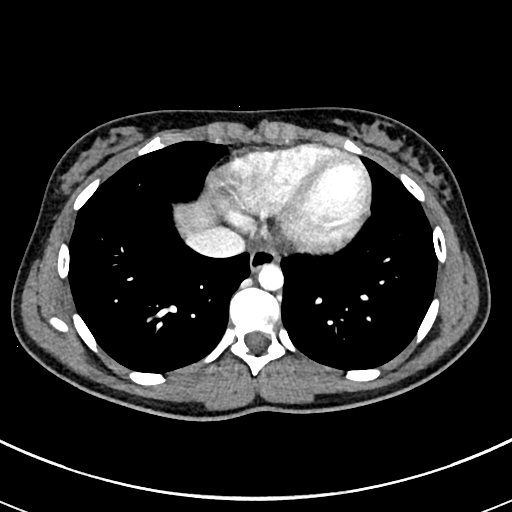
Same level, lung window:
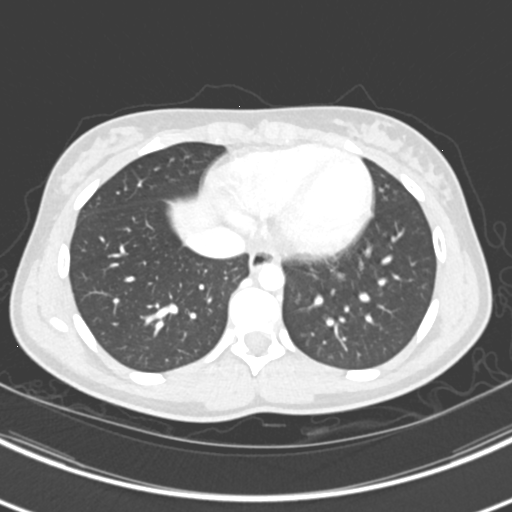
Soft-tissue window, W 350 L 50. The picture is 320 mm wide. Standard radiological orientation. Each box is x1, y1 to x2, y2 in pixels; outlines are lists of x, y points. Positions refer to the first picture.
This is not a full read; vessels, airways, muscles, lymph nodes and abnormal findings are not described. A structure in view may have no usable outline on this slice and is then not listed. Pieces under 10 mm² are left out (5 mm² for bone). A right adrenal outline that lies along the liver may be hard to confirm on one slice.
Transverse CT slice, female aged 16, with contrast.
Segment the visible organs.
Right breast at outline [117, 125, 138, 126, 145, 132, 145, 138, 105, 158, 68, 196, 62, 199, 54, 199, 52, 197, 54, 185, 73, 159, 97, 135]. The right lung is at outline [181, 142, 219, 144, 226, 151, 207, 169, 195, 196, 168, 202, 171, 225, 183, 244, 194, 252, 208, 258, 233, 258, 240, 264, 246, 264, 249, 273, 230, 295, 225, 328, 209, 352, 167, 371, 139, 371, 122, 364, 106, 351, 82, 318, 68, 276, 70, 241, 80, 209, 109, 178, 133, 160] with a hole [170, 303, 174, 303, 178, 311, 168, 313, 162, 319, 164, 324, 155, 333, 156, 321, 147, 324, 145, 318]. Liver at outline [202, 191, 207, 193, 217, 192, 224, 195, 228, 202, 227, 209, 221, 221, 217, 225, 201, 229, 189, 238, 183, 239, 180, 236, 174, 221, 173, 208, 176, 204, 193, 204]. Heart at outline [304, 144, 345, 150, 360, 160, 369, 175, 370, 214, 349, 242, 332, 254, 313, 254, 294, 248, 272, 217, 236, 211, 230, 207, 230, 201, 223, 193, 205, 189, 209, 171, 225, 156]. Spinal canal: outline [253, 331, 261, 332, 267, 337, 269, 341, 268, 346, 261, 353, 253, 353, 244, 341, 247, 334]. The esophagus is at outline [257, 248, 275, 250, 278, 255, 278, 263, 265, 263, 259, 271, 252, 272, 250, 266, 250, 256, 251, 252]. Left lung: outline [364, 159, 371, 160, 396, 178, 419, 203, 431, 229, 436, 261, 435, 283, 415, 334, 397, 354, 374, 367, 342, 369, 309, 357, 290, 338, 282, 320, 285, 281, 282, 263, 290, 258, 315, 260, 333, 256, 356, 238, 372, 215, 373, 186] with a hole [361, 293, 368, 295, 366, 302, 359, 298] with a hole [318, 295, 322, 302, 315, 305, 313, 301]. Left breast at outline [332, 118, 360, 123, 385, 120, 391, 124, 438, 164, 451, 186, 452, 200, 447, 200, 404, 162, 351, 138, 341, 127, 330, 121]. Skeleton at x1=50 y1=318 x2=67 y2=331; outline [63, 244, 67, 248, 69, 261, 67, 273, 62, 277, 58, 272, 57, 262, 59, 251]; outline [74, 315, 79, 316, 92, 335, 95, 341, 96, 350, 93, 350, 78, 333, 74, 324]; outline [95, 180, 98, 181, 95, 190, 80, 207, 77, 209, 74, 208, 76, 198, 85, 188]; outline [135, 372, 159, 374, 164, 380, 158, 384, 140, 384, 130, 377, 130, 375]; x1=139 y1=137 x2=163 y2=154; outline [246, 288, 257, 288, 267, 292, 276, 300, 278, 316, 276, 319, 270, 316, 267, 323, 271, 324, 271, 330, 284, 350, 282, 355, 264, 364, 255, 375, 252, 373, 250, 366, 231, 349, 238, 340, 236, 335, 214, 359, 208, 362, 205, 360, 218, 346, 226, 331, 228, 329, 233, 330, 236, 327, 230, 315, 231, 301, 238, 292] with a hole [258, 329, 270, 333, 272, 343, 266, 355, 255, 357, 246, 353, 248, 349, 243, 337, 245, 333]; x1=279 y1=330 x2=294 y2=350; x1=344 y1=140 x2=360 y2=153; outline [351, 370, 377, 370, 379, 374, 373, 379, 358, 381, 346, 377, 347, 373]; outline [402, 174, 407, 176, 421, 189, 424, 195, 424, 198, 422, 200, 418, 199, 404, 185, 401, 179]; outline [434, 300, 438, 301, 437, 313, 426, 334, 418, 341, 418, 330]; outline [437, 227, 441, 230, 445, 242, 446, 256, 443, 261, 441, 261, 438, 258, 434, 247, 433, 234, 434, 230]. Outer skin contour at outline [320, 106, 366, 110, 405, 124, 442, 156, 457, 181, 485, 263, 490, 308, 478, 336, 449, 366, 399, 395, 350, 409, 320, 413, 260, 411, 216, 421, 190, 421, 139, 411, 85, 392, 49, 371, 22, 346, 11, 319, 14, 282, 48, 180, 61, 157, 79, 138, 110, 120, 156, 110, 271, 110].